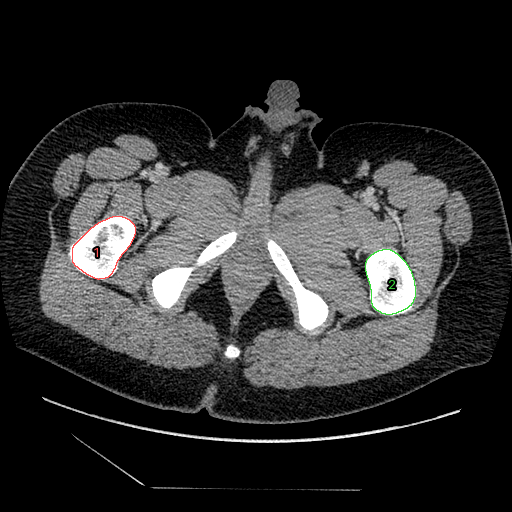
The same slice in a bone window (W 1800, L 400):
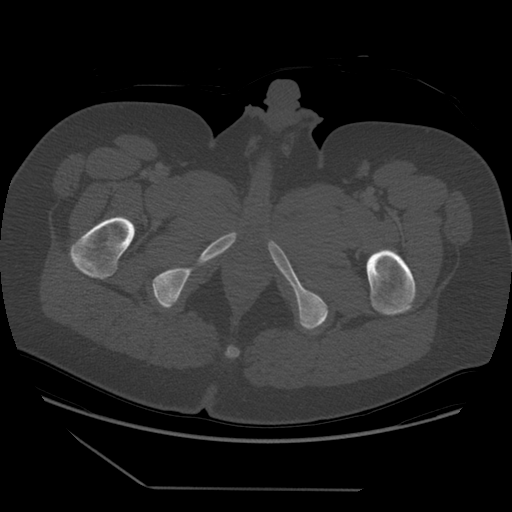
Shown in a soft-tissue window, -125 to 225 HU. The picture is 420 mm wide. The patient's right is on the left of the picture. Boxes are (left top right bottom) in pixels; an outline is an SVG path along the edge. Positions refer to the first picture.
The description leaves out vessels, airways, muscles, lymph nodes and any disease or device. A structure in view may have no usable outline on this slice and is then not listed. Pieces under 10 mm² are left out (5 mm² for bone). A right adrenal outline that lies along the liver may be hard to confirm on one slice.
Axial CT, 15 y, boy, with intravenous and oral contrast.
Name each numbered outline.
1: right proximal femur
2: left proximal femur
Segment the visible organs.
| Organ or tissue | Where |
|---|---|
| Right proximal femur | outline M112 216H122L129 219L135 226V234L130 245L117 261L112 273L108 277L97 279L74 265L72 262V247L91 227Z |
| Left proximal femur | outline M382 249L394 251L406 262L411 270L415 285V297L411 305L392 314L381 313L372 306L370 285L365 271L366 259L374 252Z |
| Other bones | (152 267 192 308); outline M230 232L236 233L235 240L231 245L223 252L211 259L201 264H198V259L201 253L212 242Z; (226 346 238 356); outline M270 240L279 246L283 251L302 286L306 290L318 295L327 306V316L320 325L312 329H307L299 322L298 307L293 288L274 263L270 255V251L268 249V242Z |
| Skin surface | outline M279 80L292 82L297 88L300 103L316 116L313 136L318 142L349 124L390 122L440 130L458 138L482 158L497 184L511 239L510 290L488 358L479 365L455 371L377 407L307 423L255 425L225 421L203 411L182 413L149 407L107 391L22 349L12 332L1 290V222L12 180L39 141L72 114L112 102L179 106L195 113L214 132H221L248 108L260 106L272 84Z |